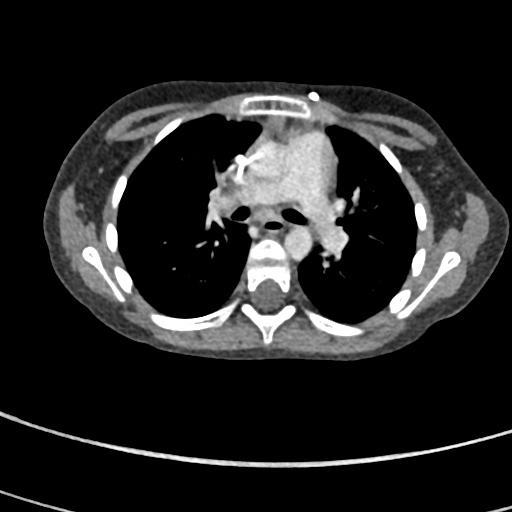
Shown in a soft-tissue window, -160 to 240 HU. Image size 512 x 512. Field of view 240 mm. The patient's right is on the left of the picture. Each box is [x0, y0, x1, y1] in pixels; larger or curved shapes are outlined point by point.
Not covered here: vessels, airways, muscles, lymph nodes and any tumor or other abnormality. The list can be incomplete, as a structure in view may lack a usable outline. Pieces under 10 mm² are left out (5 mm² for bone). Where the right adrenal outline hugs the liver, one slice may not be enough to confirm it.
Axial CT, 4-year-old female, with contrast.
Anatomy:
- Right lung: outline 214,115 226,122 250,122 259,130 245,148 225,160 222,169 215,157 211,159 214,185 207,193 200,232 203,237 193,248 197,250 205,246 217,225 227,249 227,221 240,224 245,229 249,246 235,286 216,309 194,317 177,317 155,307 134,282 118,243 118,213 128,181 146,157 183,124 with a hole 214,239 219,239 220,244 214,249 211,260 209,252
- Vertebral canal: [252, 280, 282, 311]
- Esophagus: [261, 219, 285, 232]
- Thymus: [266, 116, 285, 131]
- Left lung: outline 334,126 354,134 383,157 405,189 413,205 415,219 413,254 399,288 380,309 359,321 340,321 322,312 304,290 298,275 300,265 310,256 316,256 323,275 333,269 345,280 347,278 338,266 350,242 350,234 338,221 370,211 360,203 362,191 359,184 351,191 348,200 338,192 340,156 328,132
- Bone: outline 87,247 92,247 98,253 102,267 109,279 121,294 123,298 122,301 115,295 111,286 99,270 83,257 82,252; [106, 224, 117, 251]; [112, 176, 126, 207]; [115, 267, 131, 292]; outline 232,305 233,306 226,318 215,327 207,327 194,330 173,330 158,325 152,319 153,314 177,319 199,318 212,314 214,312; outline 177,119 180,120 177,126 156,142 155,139 157,135 169,123; [238, 96, 309, 117]; outline 245,304 249,305 261,316 274,316 278,314 286,306 292,306 294,308 294,311 288,318 281,322 273,330 271,340 267,343 264,340 264,334 261,329 242,310 242,307; [248, 266, 289, 291]; [250, 240, 284, 259]; outline 311,313 338,324 356,328 360,330 360,332 353,335 336,335 329,333 315,325 310,318; [380, 144, 401, 171]; outline 450,251 455,252 460,257 459,262 437,279 415,307 406,316 401,318 398,317 398,312 392,312 390,307 392,299 403,290 409,290 409,297 401,308 402,310 405,309 424,291 437,273 445,254; [412, 249, 425, 276]; [415, 203, 426, 229]
- Body surface (skin): outline 173,80 360,85 401,96 433,118 510,212 510,243 483,287 466,306 408,345 383,355 345,361 227,360 173,353 130,339 95,317 63,285 46,245 44,211 62,162 88,126 125,95 145,86